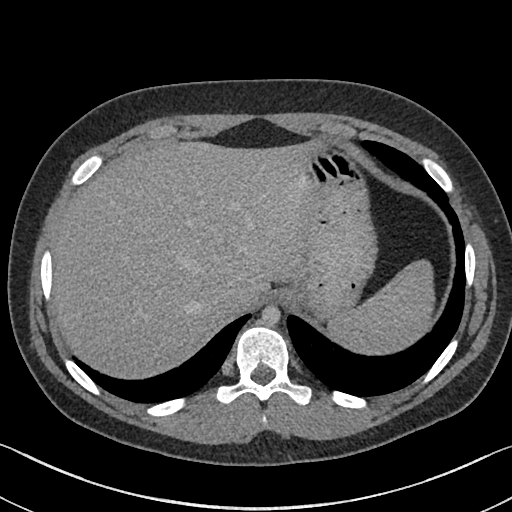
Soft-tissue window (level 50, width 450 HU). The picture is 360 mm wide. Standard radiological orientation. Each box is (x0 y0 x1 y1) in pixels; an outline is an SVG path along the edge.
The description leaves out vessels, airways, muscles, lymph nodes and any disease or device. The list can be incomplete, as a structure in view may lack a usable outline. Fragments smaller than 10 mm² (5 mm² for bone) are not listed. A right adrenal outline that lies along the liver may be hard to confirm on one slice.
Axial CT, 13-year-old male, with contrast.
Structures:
Spinal canal: (251 365 274 385)
Right lung: outline M246 316L245 322L235 334L219 368L200 387L181 397L162 401H132L99 385L81 366L85 365L117 380L153 378L178 368L196 355L221 330L235 320Z
Left lung: outline M365 141L384 144L401 152L418 164L444 192L461 229L465 275L461 316L443 350L416 379L394 391L378 395H353L325 383L298 354L288 330V318L294 316L302 320L332 344L351 354L369 358L405 352L429 334L444 313L454 287L458 260L453 226L446 212L425 190L405 179L367 149L363 144Z
Esophagus: (271 286 301 306)
Liver: outline M315 139L323 140L326 147L309 158L304 171L308 243L305 266L298 276L272 280L261 304L229 319L187 357L164 372L121 379L87 365L71 352L54 310V251L72 197L111 160L128 150L172 142L195 141L221 148L265 149Z
Spleen: outline M419 260H429L432 266L434 307L429 324L414 342L390 353L374 354L343 342L328 330L331 321L372 298L399 270Z
Stomach: outline M332 147L350 157L365 175L371 219L377 234V252L371 276L357 303L323 323L301 309L302 293L289 280L304 273L309 257L307 167L314 155Z
Bones: (41 252 51 297); outline M67 361L74 363L92 381L98 391L97 393H94L85 388L73 377L66 366Z; outline M94 156L101 160L98 167L84 181L81 183H74L72 179L77 170L87 160Z; (148 399 183 416); outline M257 327L267 328L277 333L284 341L287 351V377L291 384L310 390L307 403L297 402L284 391H274L266 399H260L250 391L241 393L227 403L218 399L217 393L220 387L235 386L240 381V368L237 362L238 342L247 330Z with a hole M260 359L276 371V376L264 386L253 382L249 377L250 372Z; (333 392 365 408); outline M424 160L431 161L444 171L451 183L450 190L447 191L444 189L427 171L424 165Z; outline M454 341L456 342V346L451 357L432 378L425 381L426 376L438 358L445 349Z; (465 245 475 283)
Skin surface: outline M272 78L342 80L388 90L437 116L471 150L489 178L511 228L510 340L491 376L478 395L457 413L374 449L323 461L267 467L202 463L125 445L79 425L64 415L36 382L20 352L10 319L8 260L12 232L20 202L37 165L67 128L95 107L122 94L184 82Z